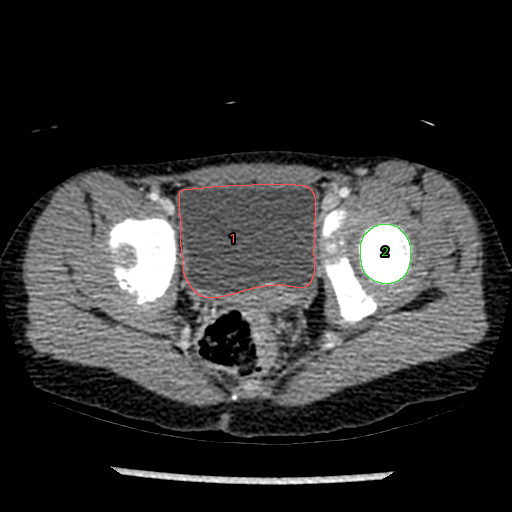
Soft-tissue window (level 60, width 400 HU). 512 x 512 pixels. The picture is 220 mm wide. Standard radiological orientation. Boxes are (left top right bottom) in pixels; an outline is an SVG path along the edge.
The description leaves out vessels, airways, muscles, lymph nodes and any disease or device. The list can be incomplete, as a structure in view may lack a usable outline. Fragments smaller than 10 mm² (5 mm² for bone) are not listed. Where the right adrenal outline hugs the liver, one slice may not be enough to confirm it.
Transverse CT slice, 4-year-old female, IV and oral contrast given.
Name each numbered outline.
1: urinary bladder
2: left femoral head
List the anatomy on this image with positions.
The urinary bladder is at outline M252 184H295L312 190L315 197L313 277L304 287L278 284L212 298L201 296L191 288L183 273L179 191Z; 25.9 cm². Rectum at outline M231 306L251 308L264 315L279 339V356L275 367L251 381H235L209 370L198 361L193 350L192 338L197 323L210 314Z; 9.7 cm². Left femoral head: outline M378 224L397 226L406 235L410 244L409 267L405 275L395 282L381 283L374 281L364 273L361 266L360 242L362 237L370 228Z; 4.7 cm². Other bones at outline M127 219H161L173 231L176 253L169 285L162 295L140 304L137 302L136 291L131 293L126 288H122L115 275L116 269L121 268L123 272H128L138 263L137 250L132 244L120 241L115 247L111 242L112 229Z; (323 211 343 235); outline M341 258L347 259L353 275L360 284L365 295L367 297L370 296L376 303V308L373 312L354 321L344 320L345 318L340 312V305L338 303L332 281L326 271V266L337 265L341 261Z. Skin surface at outline M258 150L389 156L412 160L456 177L479 197L510 253L511 272L510 303L488 361L476 382L453 397L410 407L372 425L322 435L280 438L235 437L165 429L62 399L40 387L24 363L1 303L4 299L1 245L31 206L65 179L97 166Z.